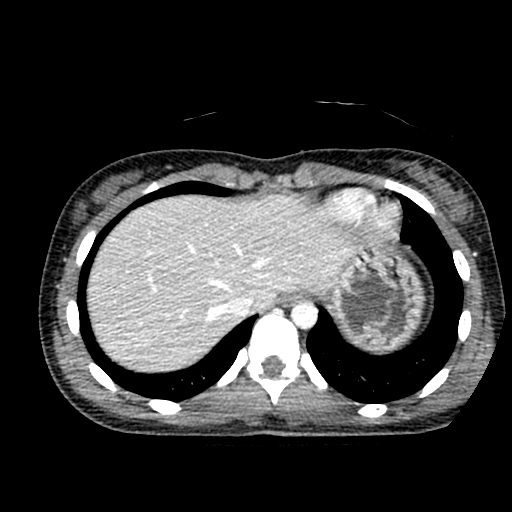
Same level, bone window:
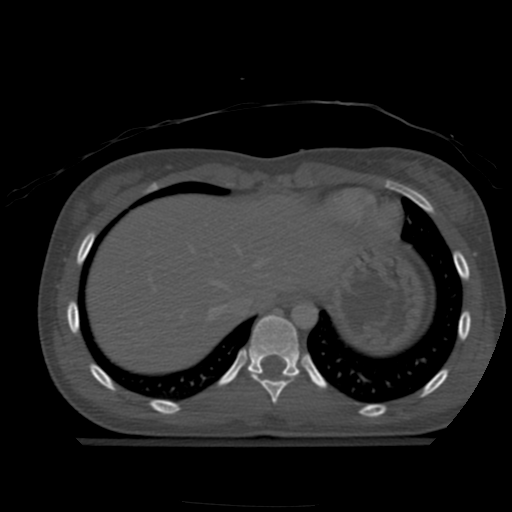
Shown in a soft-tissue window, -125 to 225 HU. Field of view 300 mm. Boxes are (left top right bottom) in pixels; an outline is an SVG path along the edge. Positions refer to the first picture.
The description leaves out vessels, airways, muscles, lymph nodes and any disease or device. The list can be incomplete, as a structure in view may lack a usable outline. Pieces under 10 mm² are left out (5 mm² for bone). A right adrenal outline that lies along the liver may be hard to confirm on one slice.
Axial CT, 13-year-old girl, contrast-enhanced.
On this slice:
- Spinal canal: (261 355 285 377)
- Right lung: outline M104 232L92 255L83 289L89 330L97 347L112 364L131 374L164 376L195 366L237 326L251 319L247 340L238 349L231 364L215 381L181 399L152 397L124 387L96 362L80 328L78 296L85 262L97 239Z; outline M181 182H202L205 184H210L225 189L227 192L222 195L196 192L173 193L170 195L155 197L148 201L137 204V202L140 199L158 190H161L174 184H179Z; 18.1 cm²
- Left lung: outline M403 198L410 200L431 219L451 254L461 283V308L455 341L443 364L418 389L386 401H360L335 387L320 372L308 350V335L323 311L347 347L371 358H388L410 348L427 332L436 310V284L427 263L402 238L404 221L412 222L404 214Z; 34.8 cm²
- Heart: outline M350 187L370 188L385 197L392 196L398 200L401 222L399 239L393 247H383L362 233L344 228L321 216L318 203L328 195Z; 11.9 cm²
- Esophagus: (282 294 300 307)
- Right breast: outline M128 169H140L144 171L145 176L143 180L140 183L128 187L118 193L85 224L73 230L70 227V215L74 202L78 198L84 197L90 193L109 175Z; 6.1 cm²
- Left breast: outline M392 156L411 158L428 164L458 183L471 197L474 207L473 220L464 225L452 222L438 201L425 187L409 177L386 169L385 162Z; 8.5 cm²
- Liver: outline M183 195L208 196L228 203L271 195L295 198L326 222L354 234L365 247L344 260L334 281L324 291L285 290L277 295L271 307L251 314L254 298L247 295L211 306L207 310L210 321L224 314L241 318L193 363L161 372L131 369L113 360L94 333L87 301L92 267L104 241L127 215L151 202Z; 107.6 cm²
- Stomach: outline M372 247L399 249L415 269L424 290L423 313L413 335L402 346L384 352L368 351L349 342L328 310L330 293L344 262Z; 27.1 cm²
- Bones: (66 301 79 334); outline M91 231L95 234L93 241L87 254L79 265L76 262L78 248L85 236Z; outline M91 363L99 367L109 377L116 389L114 391L101 384L91 374L89 368V365Z; (145 182 158 192); (149 400 180 414); outline M274 312L281 314L283 318L292 323L297 333L299 358L303 354H308L325 381L326 387L320 389L310 379L298 359L299 373L283 388L274 403L261 384L250 376L247 370L250 362L248 358L230 382L219 386L218 382L234 363L239 352L244 348L247 350L250 346L253 330L258 321Z with a hole M273 354L286 365L282 370V375L287 376L288 380L261 379L258 376L263 372L261 362Z; (359 404 386 417); outline M386 180L396 182L415 190L431 204L434 212L432 213L427 211L401 192L386 187Z; outline M443 369L448 370L447 377L444 381L433 391L421 397L420 395L424 387Z; outline M457 250L463 255L469 267L470 274L468 279L466 280L461 277L454 262L453 254Z; (458 310 471 340)
- Skin surface: outline M378 147L416 150L447 163L473 187L489 221L501 275L505 313L483 373L468 399L444 427L423 428L415 433L375 435L362 429L356 435L345 436L298 435L290 429L278 433H250L242 429L236 435L146 434L133 428L103 427L78 412L64 398L44 360L38 332V294L58 216L69 196L92 173L125 156L165 149L228 150L271 159L316 148Z